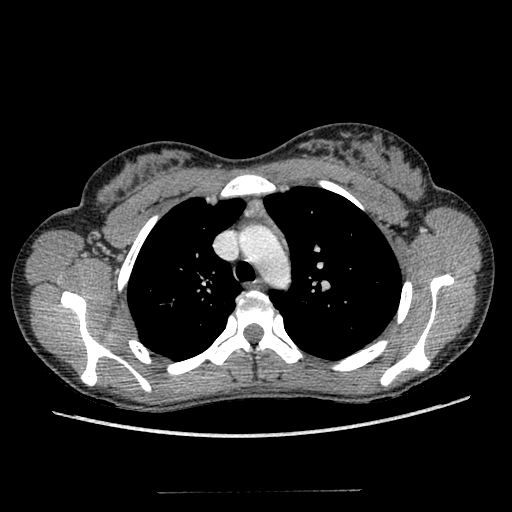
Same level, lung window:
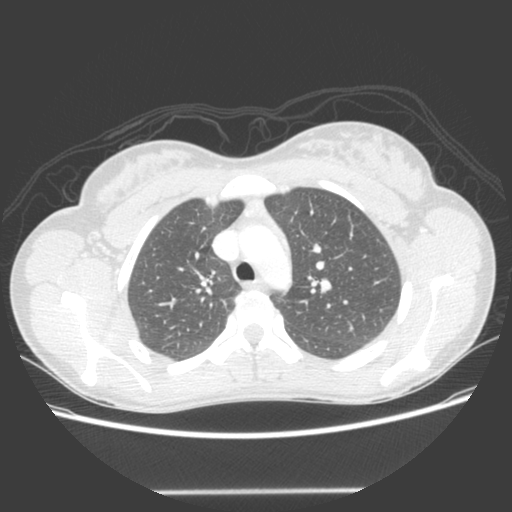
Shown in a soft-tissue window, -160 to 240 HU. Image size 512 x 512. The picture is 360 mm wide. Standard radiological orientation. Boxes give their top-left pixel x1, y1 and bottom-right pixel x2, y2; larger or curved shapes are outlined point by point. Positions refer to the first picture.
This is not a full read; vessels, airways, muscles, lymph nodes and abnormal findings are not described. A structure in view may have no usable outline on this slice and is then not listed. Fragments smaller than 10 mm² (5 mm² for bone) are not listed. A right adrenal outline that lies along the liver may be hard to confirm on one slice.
CT, axial slice, female, 16 years old, with intravenous and oral contrast.
Anatomy:
The right breast is at outline [156, 141, 174, 141, 197, 147, 214, 155, 221, 166, 171, 169, 158, 175, 104, 213, 96, 217, 85, 214, 82, 209, 82, 192, 93, 173, 117, 154]. Right lung at outline [192, 199, 199, 199, 212, 209, 231, 200, 242, 203, 238, 216, 217, 232, 211, 241, 213, 253, 228, 266, 238, 288, 217, 335, 197, 352, 176, 358, 152, 349, 143, 341, 132, 314, 128, 289, 138, 256, 154, 228, 174, 208] with a hole [199, 274, 212, 277, 210, 294, 200, 288]. The vertebral canal is at x1=244 y1=324 x2=263 y2=341. The esophagus is at x1=253 y1=281 x2=265 y2=290. Left lung at outline [295, 188, 325, 190, 358, 208, 384, 238, 399, 272, 399, 299, 392, 316, 375, 336, 342, 357, 321, 357, 300, 347, 289, 335, 284, 317, 274, 301, 292, 285, 292, 258, 286, 235, 264, 202, 269, 196, 285, 194] with a hole [315, 244, 321, 249, 318, 253, 312, 250] with a hole [318, 261, 324, 263, 320, 270, 315, 266] with a hole [323, 278, 330, 282, 331, 288, 323, 293, 317, 287, 312, 292, 311, 280]. Left breast at outline [336, 123, 376, 126, 404, 140, 422, 157, 431, 182, 428, 210, 423, 217, 415, 217, 394, 191, 357, 169, 322, 158, 271, 153, 299, 134]. Bone at outline [65, 291, 76, 294, 84, 299, 86, 303, 86, 329, 89, 335, 110, 353, 126, 362, 146, 380, 150, 387, 148, 391, 141, 386, 137, 378, 123, 363, 106, 355, 102, 355, 97, 358, 95, 366, 97, 377, 95, 383, 90, 385, 83, 381, 81, 376, 87, 365, 87, 350, 79, 330, 79, 320, 77, 318, 77, 314, 61, 303, 61, 296]; outline [154, 217, 156, 218, 155, 223, 146, 235, 137, 252, 126, 282, 119, 289, 118, 278, 120, 270, 128, 253, 141, 229, 150, 219]; outline [131, 340, 139, 342, 145, 348, 150, 360, 149, 363, 144, 363, 135, 355, 129, 346, 129, 342]; outline [252, 291, 258, 291, 267, 297, 267, 302, 261, 298, 257, 300, 258, 308, 262, 312, 271, 309, 273, 319, 277, 315, 281, 317, 283, 329, 292, 343, 292, 345, 287, 345, 297, 350, 300, 357, 292, 363, 287, 363, 271, 348, 261, 348, 259, 342, 264, 334, 263, 328, 252, 322, 243, 329, 242, 333, 249, 344, 246, 350, 242, 347, 234, 350, 220, 365, 205, 357, 190, 370, 180, 374, 170, 373, 168, 368, 171, 364, 193, 358, 207, 350, 226, 328, 229, 317, 233, 316, 237, 320, 236, 312, 242, 313, 242, 310, 245, 310, 244, 300, 249, 297, 247, 294]; x1=221 y1=175 x2=275 y2=196; outline [322, 181, 328, 181, 339, 186, 353, 196, 361, 204, 362, 207, 359, 207, 343, 195, 323, 187, 320, 184]; outline [380, 341, 385, 342, 383, 350, 362, 366, 347, 371, 335, 369, 347, 358]; outline [446, 274, 451, 276, 454, 280, 453, 283, 450, 285, 441, 286, 436, 292, 435, 314, 433, 317, 434, 319, 428, 330, 424, 342, 424, 355, 429, 364, 423, 370, 418, 370, 413, 367, 403, 369, 389, 383, 384, 385, 380, 380, 386, 370, 403, 359, 412, 350, 418, 342, 430, 319, 433, 304, 430, 289, 431, 281, 435, 277]; x1=398 y1=283 x2=412 y2=322. The body surface (skin) is at outline [340, 122, 377, 126, 405, 140, 421, 155, 434, 180, 463, 199, 487, 231, 494, 264, 487, 313, 468, 349, 446, 370, 401, 395, 368, 403, 338, 403, 309, 397, 245, 399, 151, 412, 123, 409, 75, 392, 31, 349, 12, 306, 10, 286, 16, 258, 40, 224, 78, 201, 88, 179, 107, 160, 134, 146, 157, 141, 182, 142, 220, 156, 248, 158, 312, 128].